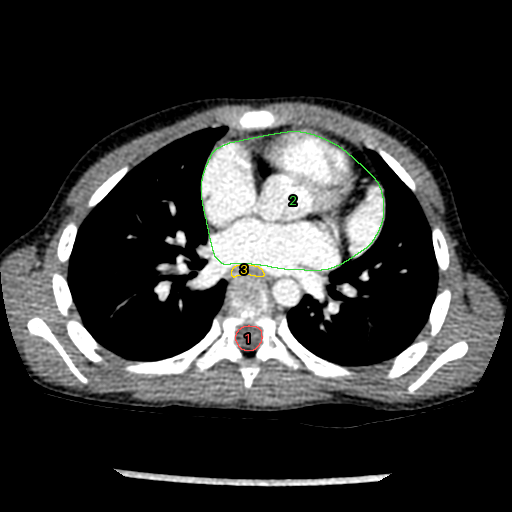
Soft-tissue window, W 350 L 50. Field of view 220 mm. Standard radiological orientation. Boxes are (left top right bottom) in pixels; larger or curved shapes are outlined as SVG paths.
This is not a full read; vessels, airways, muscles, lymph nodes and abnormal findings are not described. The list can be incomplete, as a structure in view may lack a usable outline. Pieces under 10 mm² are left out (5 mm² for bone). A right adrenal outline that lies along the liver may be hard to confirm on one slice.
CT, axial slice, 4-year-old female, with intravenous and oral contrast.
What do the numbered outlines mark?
1: spinal canal
2: heart
3: esophagus
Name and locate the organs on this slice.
| Organ or tissue | Where |
|---|---|
| Spinal canal | outline M248 325L256 326L261 330V342L253 350L241 349L235 340V335L238 329Z |
| Right lung | outline M209 128H224L225 131L213 143L199 178V198L207 234L194 249L203 264L199 268L192 267L191 259L178 252L172 261H161L154 266L159 279L152 290L160 302H165L172 289V278L184 276L185 287L191 292H204L223 284L221 304L205 334L188 348L156 359L125 357L92 335L72 296L68 277L78 231L90 213L135 167L176 140Z with a hole M167 199L176 205L174 217L164 201Z with a hole M177 229L186 233L188 242L184 248L171 246L163 240Z |
| Left lung | outline M374 154L416 200L431 235L437 280L427 317L404 348L378 361L347 364L318 355L299 341L290 328L288 314L302 306L310 317L320 316L317 328L326 334L347 299L365 302L370 298L368 293H360L349 281L338 282L332 276L365 254L384 228L386 189Z with a hole M378 261L382 266L370 272L369 281L360 282L357 279L360 271Z |
| Heart | outline M287 131L314 134L338 145L375 178L383 197V218L379 230L366 248L328 269L223 264L214 256L201 199V180L208 159L216 148L229 142Z |
| Esophagus | (231 264 264 277) |
| Bones | outline M37 317L40 318L49 328L51 333L71 360V362L80 374L86 379L85 382L80 380L69 368V366L59 352L49 341L40 335H36L30 332L27 325L30 320Z; (52 275 71 314); (57 225 76 260); outline M70 322H77L91 336L95 342L93 351L99 356V360L94 361L88 358L73 342L68 333V325Z; outline M124 168L126 171L119 180L99 201L91 205L89 201L97 189L110 177Z; outline M215 320L218 322L219 325V334L195 356L182 372L145 373L137 372L131 368L133 366H137L143 363L157 362L172 358L191 349L206 336L212 328Z; outline M244 311H251L253 313L251 316L248 315L242 318L240 323L235 326L233 343L238 349L240 356L233 360L226 357L219 358L208 367L201 370L197 365L198 361L222 337L224 332L223 322L227 318H241V315Z; (240 111 273 127); (242 368 258 387); outline M261 319H270L274 321V336L282 343L288 356L296 361L297 367L288 365L282 359L277 357H269L265 360L258 357L257 352L263 343V328L257 324V322Z; outline M283 319H285L289 332L299 344L314 356L335 366H338L344 372L340 375L322 376L317 375L312 370L309 369L302 359L287 345L279 334L278 328Z; outline M381 152H384L392 157L404 169L414 183L413 188L402 180L383 158L380 153Z; outline M418 343H424L426 345L425 353L408 370L398 376L391 377L390 372L395 365L397 357L409 347Z; outline M458 342H465L467 345L466 352L461 357L443 363L422 384L411 392L409 390V387L429 368L441 354Z; outline M445 291L449 292L450 294L447 312L439 330L435 334H432V324L430 320L432 306L436 298Z; (433 230 448 268) |
| Skin surface | outline M274 96H321L369 108L409 130L436 157L448 179L471 246L507 295V308L497 339L474 386L448 404L420 412L378 411L346 405L253 412L88 403L60 395L41 385L26 367L1 305V247L29 229L42 216L77 161L114 130L159 110L190 101Z |